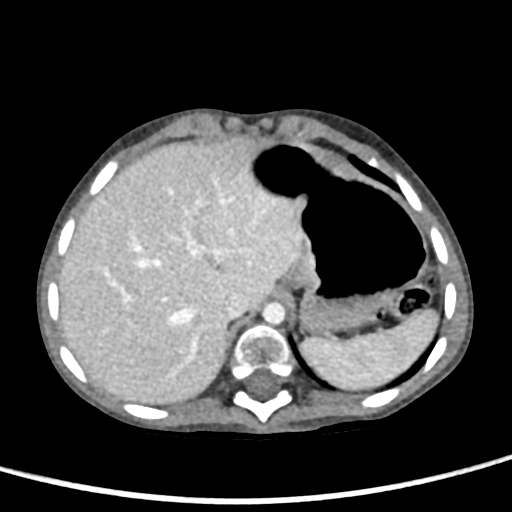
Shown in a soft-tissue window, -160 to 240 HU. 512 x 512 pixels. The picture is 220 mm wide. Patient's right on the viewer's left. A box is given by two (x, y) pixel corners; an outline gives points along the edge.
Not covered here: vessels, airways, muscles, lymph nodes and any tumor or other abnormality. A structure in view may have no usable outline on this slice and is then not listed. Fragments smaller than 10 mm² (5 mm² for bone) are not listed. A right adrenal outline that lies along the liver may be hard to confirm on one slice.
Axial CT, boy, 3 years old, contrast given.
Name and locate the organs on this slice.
Liver at outline (242, 137) (276, 139) (254, 153) (249, 161) (248, 175) (253, 185) (263, 193) (297, 202) (293, 259) (259, 304) (236, 295) (225, 300) (223, 309) (227, 324) (221, 364) (212, 382) (202, 392) (165, 404) (139, 403) (118, 397) (85, 370) (62, 328) (62, 268) (80, 220) (118, 174) (148, 153) (178, 142). Spinal canal at (248, 372)-(276, 397). Stomach: outline (275, 143) (304, 148) (330, 167) (386, 190) (408, 209) (419, 225) (428, 252) (424, 271) (416, 280) (380, 301) (368, 320) (329, 330) (315, 331) (302, 326) (299, 303) (304, 290) (295, 289) (289, 280) (298, 248) (296, 215) (300, 203) (264, 191) (255, 184) (250, 173) (255, 155). Spleen at outline (429, 309) (437, 312) (438, 323) (428, 345) (402, 372) (371, 389) (346, 390) (329, 383) (313, 371) (299, 349) (300, 343) (310, 337) (349, 340) (391, 329). Large intestine: outline (431, 263) (435, 266) (437, 273) (437, 284) (433, 290) (431, 304) (405, 318) (385, 317) (375, 322) (374, 315) (379, 304) (418, 282) (426, 273). The bones are at (48, 283)-(58, 319); (58, 220)-(74, 254); (60, 347)-(85, 381); (91, 162)-(116, 194); (124, 404)-(167, 418); (233, 326)-(290, 378); outline (282, 391) (286, 391) (291, 399) (287, 403) (276, 408) (264, 421) (262, 421) (253, 411) (246, 407) (238, 405) (234, 401) (236, 394) (238, 392) (243, 392) (250, 399) (260, 403) (265, 403) (274, 399); (363, 389)-(398, 407); (396, 175)-(421, 210); (425, 338)-(446, 370); (431, 228)-(447, 263); (445, 284)-(455, 317). Skin surface at outline (200, 108) (246, 113) (285, 109) (328, 112) (366, 127) (405, 161) (431, 192) (449, 221) (461, 247) (471, 283) (471, 334) (462, 357) (444, 378) (404, 407) (369, 421) (292, 434) (195, 433) (176, 436) (149, 433) (119, 421) (85, 401) (64, 381) (46, 351) (36, 305) (40, 262) (56, 217) (83, 175) (118, 138) (161, 116).